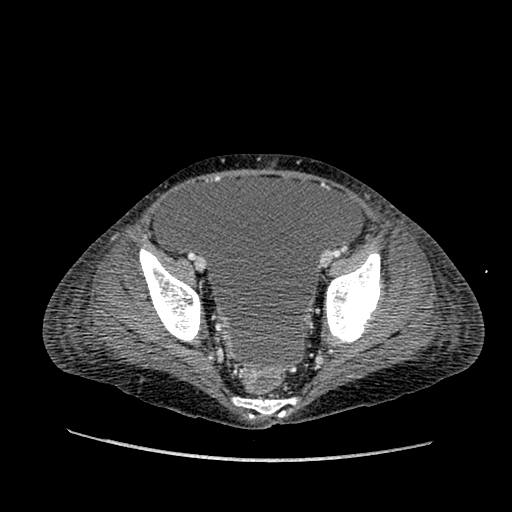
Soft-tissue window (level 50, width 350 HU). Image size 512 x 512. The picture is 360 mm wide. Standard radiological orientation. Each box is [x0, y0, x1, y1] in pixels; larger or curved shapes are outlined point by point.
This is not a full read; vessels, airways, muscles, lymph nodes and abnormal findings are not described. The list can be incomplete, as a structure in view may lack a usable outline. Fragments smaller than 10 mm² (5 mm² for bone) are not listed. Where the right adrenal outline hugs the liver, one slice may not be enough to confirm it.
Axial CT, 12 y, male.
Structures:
[{"structure": "rectum", "location": ["[241, 371, 282, 395]"], "area": "4.1 cm²"},
{"structure": "bones", "location": ["outline 143,249 155,256 170,275 190,287 198,296 200,302 199,328 190,340 183,340 175,336 160,319 154,307 140,261 140,252", "outline 234,398 245,400 261,400 263,402 266,400 289,400 293,398 295,400 295,403 293,404 287,402 271,413 262,413 254,408 236,404 233,400", "outline 372,253 379,256 380,295 375,308 363,324 364,330 359,337 352,341 341,340 330,331 327,322 328,288 336,278 361,267"]},
{"structure": "skin surface", "location": ["outline 240,153 297,155 332,165 372,188 419,225 449,257 478,302 484,336 476,359 454,375 390,401 264,429 239,429 187,417 146,403 112,385 73,375 58,367 44,346 42,325 48,302 71,266 100,235 168,177 206,158"]}]